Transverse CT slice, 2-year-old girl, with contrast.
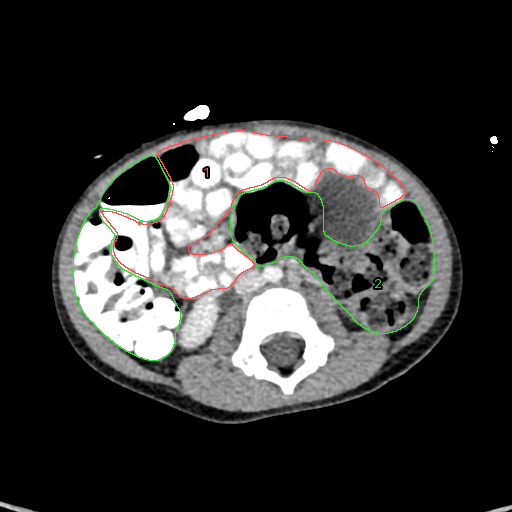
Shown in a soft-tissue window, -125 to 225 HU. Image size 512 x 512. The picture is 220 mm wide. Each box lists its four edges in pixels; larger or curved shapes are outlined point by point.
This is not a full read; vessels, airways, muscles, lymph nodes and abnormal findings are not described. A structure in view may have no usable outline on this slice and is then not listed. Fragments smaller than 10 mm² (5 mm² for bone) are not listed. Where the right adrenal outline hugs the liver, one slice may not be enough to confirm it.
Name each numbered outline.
1: small intestine
2: large intestine
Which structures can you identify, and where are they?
Small intestine: outline (236, 130) (339, 142) (378, 162) (402, 184) (406, 192) (380, 207) (377, 193) (366, 187) (360, 176) (341, 175) (331, 168) (320, 173) (311, 190) (285, 177) (275, 177) (261, 185) (243, 189) (234, 196) (231, 208) (211, 232) (192, 243) (188, 250) (193, 254) (206, 254) (230, 243) (254, 265) (242, 272) (229, 287) (212, 289) (192, 298) (180, 297) (172, 288) (121, 264) (113, 252) (117, 233) (101, 211) (116, 212) (143, 224) (158, 221) (167, 209) (173, 185) (157, 152) (201, 136). Large intestine: outline (151, 154) (158, 160) (170, 184) (161, 215) (154, 220) (142, 221) (107, 208) (101, 208) (99, 214) (115, 235) (110, 249) (118, 264) (132, 274) (169, 290) (179, 308) (180, 320) (173, 347) (158, 360) (138, 357) (105, 336) (80, 309) (72, 275) (75, 244) (86, 216) (96, 206) (107, 185) (123, 169); outline (275, 180) (284, 180) (306, 192) (317, 193) (323, 205) (324, 233) (351, 246) (365, 242) (373, 234) (380, 223) (382, 211) (403, 199) (417, 203) (431, 232) (434, 273) (419, 295) (417, 311) (409, 323) (388, 333) (370, 331) (358, 324) (297, 258) (285, 256) (258, 266) (234, 243) (230, 215) (237, 197). Right kidney: left=178, top=294, right=218, bottom=349. Urinary bladder: outline (327, 171) (341, 178) (358, 178) (363, 187) (376, 196) (378, 221) (370, 234) (361, 242) (343, 241) (331, 236) (326, 231) (325, 204) (318, 189) (318, 183). Bones: outline (280, 288) (298, 293) (317, 328) (333, 341) (325, 363) (302, 378) (288, 394) (273, 381) (258, 379) (253, 374) (247, 375) (232, 361) (242, 341) (250, 302) (256, 296) with a hole (285, 330) (297, 332) (305, 340) (305, 362) (290, 377) (281, 378) (266, 368) (266, 361) (259, 352) (259, 344) (267, 335). The skin surface is at outline (197, 116) (222, 121) (293, 119) (336, 128) (382, 148) (423, 181) (443, 208) (457, 238) (462, 288) (448, 329) (420, 361) (381, 387) (342, 403) (254, 421) (222, 423) (189, 415) (129, 390) (104, 377) (81, 358) (63, 331) (53, 298) (52, 261) (60, 229) (77, 199) (100, 175) (139, 147) (175, 131).